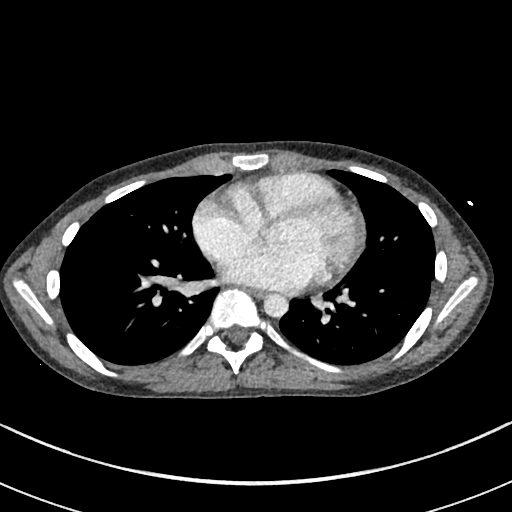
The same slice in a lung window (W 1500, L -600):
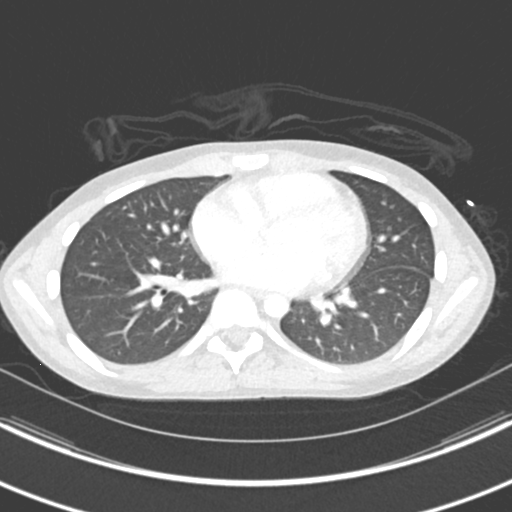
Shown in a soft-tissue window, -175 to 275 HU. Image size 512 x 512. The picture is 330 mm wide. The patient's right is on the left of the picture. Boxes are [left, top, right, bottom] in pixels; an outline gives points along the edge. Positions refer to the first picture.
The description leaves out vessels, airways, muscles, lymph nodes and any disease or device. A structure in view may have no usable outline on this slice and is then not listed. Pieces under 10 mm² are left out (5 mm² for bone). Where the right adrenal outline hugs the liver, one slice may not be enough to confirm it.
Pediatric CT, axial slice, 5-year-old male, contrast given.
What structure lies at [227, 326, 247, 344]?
Spinal canal.
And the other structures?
Right lung: outline 225,174 229,178 196,205 188,233 213,274 189,280 180,273 174,277 138,275 139,290 156,284 181,294 190,304 193,296 216,289 205,321 182,346 155,361 122,364 97,355 72,329 60,299 60,268 66,250 80,228 105,205 154,182 167,178 with a hole 152,258 160,263 157,268 151,264 with a hole 158,289 163,297 156,308 151,304 151,298
Heart: outline 294,171 335,180 354,196 363,220 364,242 351,267 335,283 305,293 264,289 224,275 209,261 196,241 193,217 199,204 235,180
Esophagus: [251, 290, 266, 298]
Left lung: outline 333,170 364,176 398,192 417,208 427,223 435,251 433,277 421,312 393,346 372,359 358,363 332,363 319,359 302,350 280,328 280,321 293,300 308,301 319,313 323,326 337,312 336,304 350,308 357,305 350,295 347,280 366,250 367,222 357,196 330,174; [326, 292, 334, 299]
Bones: outline 20,280 27,285 50,317 52,321 50,324 46,322 18,291 14,285 14,282; [46, 270, 59, 298]; [62, 222, 79, 245]; outline 68,334 71,334 76,337 99,360 106,370 114,373 115,375 107,375 99,372 81,359 70,347 67,339; outline 139,181 144,182 135,189 127,192 112,201 107,202 105,200 106,197 115,190; outline 207,325 211,327 213,331 212,333 210,335 207,335 190,353 182,353 183,350 195,338 200,330; outline 254,332 261,336 261,347 258,350 248,354 244,358 238,368 237,373 234,373 230,363 223,355 215,351 210,351 208,349 209,341 214,336 217,336 225,345 226,350 238,352 245,348 246,343; outline 235,289 242,291 250,298 260,322 264,322 267,327 269,325 288,347 277,343 269,335 267,327 262,328 259,324 244,326 238,323 233,323 227,327 214,326 211,320 214,305 218,296 228,290; [232, 154, 267, 169]; outline 306,357 337,368 339,371 332,372 322,369 311,363 306,359; outline 353,166 364,168 381,174 385,177 386,180 380,181 366,175 357,173 350,168; outline 427,308 431,309 431,317 423,333 405,352 398,357 394,358 402,348 408,332 420,315; outline 421,202 427,204 435,214 436,223 433,226 429,224 421,212 419,208 419,204; [435, 251, 447, 281]; outline 471,277 476,279 475,285 440,321 437,322 438,316 456,290 461,284
Skin surface: outline 279,140 338,144 393,160 425,179 473,232 491,265 491,296 467,339 437,366 395,387 354,397 128,397 89,389 51,368 26,344 1,309 1,264 46,217 92,180 128,164 191,146